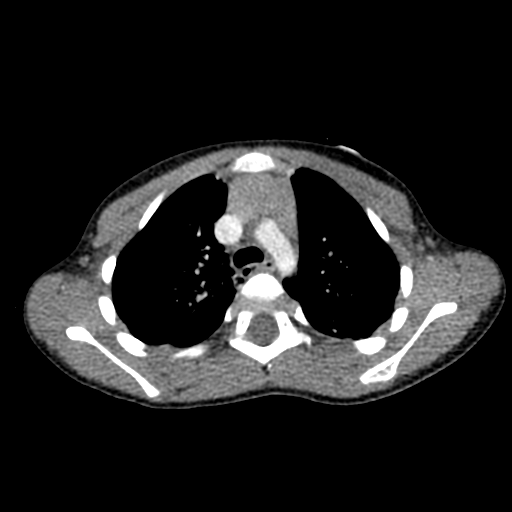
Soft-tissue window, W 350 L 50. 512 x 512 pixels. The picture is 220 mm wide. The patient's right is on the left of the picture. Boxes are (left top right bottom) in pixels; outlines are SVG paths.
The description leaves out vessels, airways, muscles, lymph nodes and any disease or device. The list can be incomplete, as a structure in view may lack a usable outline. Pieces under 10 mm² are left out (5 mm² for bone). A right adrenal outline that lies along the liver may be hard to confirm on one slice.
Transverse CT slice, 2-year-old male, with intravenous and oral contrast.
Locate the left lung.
Outline M300 169L325 176L348 195L397 263L399 283L391 311L364 337L340 336L335 327L330 333L321 331L309 321L301 303L286 290L285 281L298 275L300 262V220L292 184L293 176Z.
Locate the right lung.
Outline M205 175L213 176L226 189L225 207L213 223V235L223 248L219 264L231 279L233 297L219 325L200 341L191 345L147 343L132 333L114 305L112 281L116 263L124 248L171 195Z with a hole M202 280L206 282L208 295L197 301L195 297L202 289L199 285Z.
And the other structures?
Spinal canal: (249 315 277 344)
Thymus: outline M252 172H272L281 174L288 179L295 198L297 211V222L294 231L280 222L265 206H258L247 213L228 209V189L231 180L239 174Z
Esophagus: (241 259 275 277)
Bones: outline M73 326H80L84 328L101 346L122 363L139 374L150 385L155 388L158 393L153 396L148 395L138 381L130 373L114 362L97 346L86 341L71 339L67 335L66 330L69 327Z; (98 296 115 324); (101 256 115 282); (117 332 145 356); outline M160 195L161 200L157 207L144 225L140 227L139 223L144 213L150 204Z; (177 348 201 355); outline M242 311L251 312L249 323L241 335L242 340L261 347L270 345L280 334L275 313L284 312L294 329L299 334L308 337L309 342L302 340L296 345L286 348L266 362L262 363L235 348L230 343L231 340L235 339L239 335L236 332V325L238 315Z; (234 153 273 171); (242 273 282 299); (294 307 306 323); (355 337 385 354); outline M442 302H453L456 304V309L451 313L436 317L420 332L400 358L395 369V373L390 378L385 380L369 381L367 383H364L360 379V377L369 369L397 353L416 333L430 310L437 303Z; (368 209 388 240); (390 307 407 331); (401 266 412 296)
Skin surface: outline M272 138L337 145L363 155L398 178L442 233L480 250L495 262L507 284V295L490 327L465 354L409 388L364 403L338 405L288 396H267L222 405L166 409L126 401L86 386L60 370L40 351L24 320L28 291L41 274L72 249L97 207L116 187L141 170L181 152L221 142Z